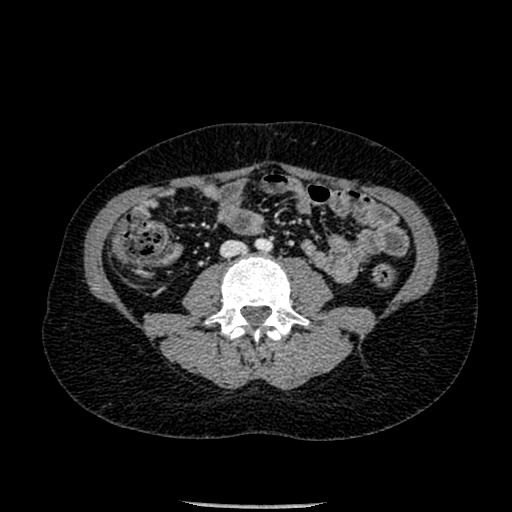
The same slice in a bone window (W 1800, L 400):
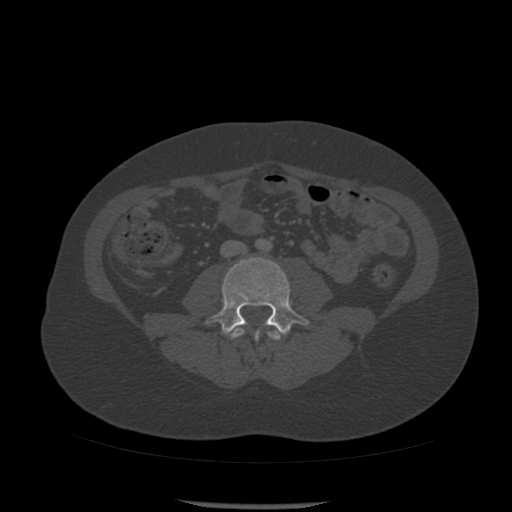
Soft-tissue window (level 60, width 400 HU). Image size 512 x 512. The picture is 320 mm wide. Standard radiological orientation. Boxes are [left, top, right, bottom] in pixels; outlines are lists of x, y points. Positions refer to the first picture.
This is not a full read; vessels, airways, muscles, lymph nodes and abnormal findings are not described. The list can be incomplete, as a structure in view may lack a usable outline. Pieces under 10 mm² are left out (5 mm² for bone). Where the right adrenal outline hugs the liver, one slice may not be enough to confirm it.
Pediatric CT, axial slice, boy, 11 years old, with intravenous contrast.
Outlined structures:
[{"structure": "large intestine", "location": ["outline 132,211 138,211 159,220 171,231 182,247 179,256 173,263 158,267 139,267 124,264 117,259 112,246 112,232 118,220 124,214", "[372, 264, 395, 287]"]},
{"structure": "small intestine", "location": ["outline 170,189 174,189 176,191 175,193 170,197 159,197 157,199 157,207 153,208 150,212 136,209 136,206 138,204", "outline 240,178 247,179 241,198 241,205 248,210 260,213 265,221 263,230 255,234 238,234 228,229 217,218 217,205 197,189 209,183 218,187 229,181", "outline 270,171 283,172 303,182 356,190 389,206 397,215 397,225 407,233 406,252 400,256 380,251 361,267 351,281 340,283 334,280 310,261 300,242 306,238 321,251 326,251 328,236 353,238 361,226 351,217 340,217 323,203 315,203 310,213 301,213 290,191 264,192 259,179"]},
{"structure": "skeleton", "location": ["outline 259,257 274,262 285,274 289,285 290,307 303,317 307,324 294,323 286,333 281,334 278,339 273,339 268,332 276,328 265,322 272,312 271,308 268,305 244,305 240,308 246,322 240,327 243,333 232,338 222,331 219,323 212,322 212,315 219,312 224,304 221,287 224,277 240,260"]},
{"structure": "outer skin contour", "location": ["outline 279,121 324,124 389,148 419,170 452,210 467,242 477,283 475,334 465,363 453,383 434,403 402,423 370,435 333,441 307,441 266,434 217,439 163,437 114,425 81,407 52,373 41,336 48,289 62,238 79,204 120,164 168,138 214,124"]}]